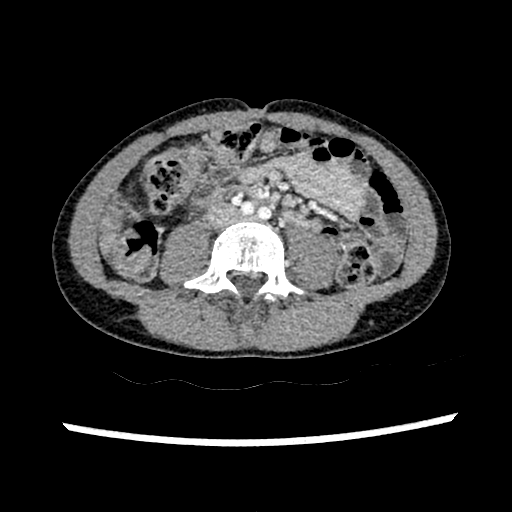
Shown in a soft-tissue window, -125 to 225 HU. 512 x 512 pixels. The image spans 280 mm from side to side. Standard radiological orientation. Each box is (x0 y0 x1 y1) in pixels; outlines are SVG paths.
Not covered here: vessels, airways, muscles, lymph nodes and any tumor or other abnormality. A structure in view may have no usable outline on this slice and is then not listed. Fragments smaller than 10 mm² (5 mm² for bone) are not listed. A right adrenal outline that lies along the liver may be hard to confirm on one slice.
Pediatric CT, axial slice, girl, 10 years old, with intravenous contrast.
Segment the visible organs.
| Structure | Location |
|---|---|
| Large intestine | outline M252 121L276 125L279 133L262 137L242 163L209 166L188 196L156 221L160 243L154 277L139 283L111 269L98 247L99 221L108 200L115 192H124L126 182L137 176L143 162L171 145L195 140L214 128Z; (335 243 376 288) |
| Small intestine | outline M283 126L352 138L372 155L390 178L400 194L407 223L403 257L392 274L386 277L379 275L372 248L364 241L336 247L309 231L288 224L282 216L284 209L298 210L320 222L348 226L340 214L299 195L287 181L251 183L230 197L198 211L186 206L193 190L209 169L247 164L260 142L278 137Z |
| Bones | outline M240 222L268 226L279 238L283 247L285 277L302 293L291 290L286 296L271 292L260 293L259 290L268 280V275L264 271L255 272L252 269H229L225 273L235 287L236 293L226 288L217 292H205L184 285L208 270L215 241L228 227Z |
| Skin surface | outline M213 98H231L252 105L285 99L316 103L368 126L403 151L435 190L443 206L451 238L447 275L430 306L407 326L371 343L324 355L291 359L190 357L165 353L111 337L82 319L63 297L52 264L54 227L66 198L82 176L125 136L174 110Z |